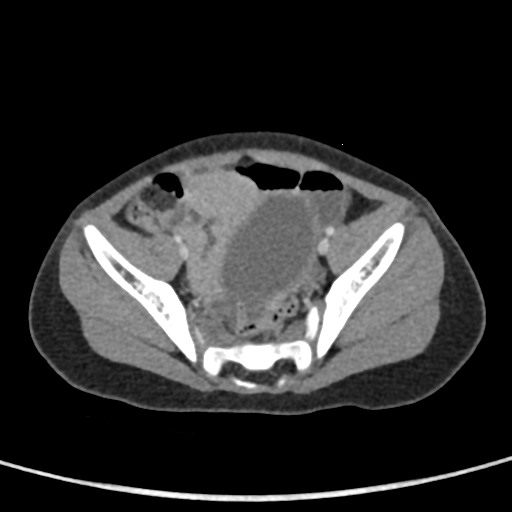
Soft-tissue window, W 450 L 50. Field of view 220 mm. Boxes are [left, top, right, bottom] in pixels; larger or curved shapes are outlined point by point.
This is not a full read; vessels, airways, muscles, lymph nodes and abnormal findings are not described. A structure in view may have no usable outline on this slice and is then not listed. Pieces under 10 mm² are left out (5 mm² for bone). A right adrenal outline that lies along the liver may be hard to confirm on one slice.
Pediatric CT, axial slice, girl, 3 years old, with contrast.
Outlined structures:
- Large intestine: outline 165,170 175,173 184,183 187,190 186,207 188,214 177,227 159,233 151,233 129,222 126,219 125,212 140,186 151,176; outline 287,294 293,294 298,299 298,307 295,314 287,317 276,327 265,329 252,335 240,336 236,333 237,302 243,302 250,307 260,305 265,310 272,311 281,305
- Small intestine: outline 256,161 335,174 348,190 346,213 339,223 323,230 317,243 312,210 301,193 277,189 261,195 222,247 216,267 218,289 205,296 196,295 188,278 188,251 177,231 189,216 189,191 183,178 187,174
- Gonads (ovaries): [206, 293, 235, 319]; [303, 261, 322, 283]
- Urinary bladder: outline 283,190 298,193 309,206 315,235 311,262 298,281 277,293 250,301 235,299 218,282 222,251 258,200
- Uterus and cervix: [264, 293, 283, 309]
- Bones: outline 88,225 94,226 134,267 172,288 186,315 188,331 194,344 195,361 180,349 145,307 102,267 86,238 84,229; outline 297,341 306,342 311,351 311,360 308,366 303,369 298,367 295,359 291,356 280,357 265,369 251,369 232,359 224,359 215,374 210,373 204,367 204,354 210,347 230,349 236,347 240,348 245,345 271,344 279,346 281,344; [307, 307, 318, 337]; outline 395,223 403,226 403,233 394,258 358,302 325,353 319,357 317,346 326,309 326,296 333,283
- Skin surface: outline 236,130 277,130 324,142 400,178 430,203 465,254 485,305 485,326 474,352 437,391 414,403 391,409 347,406 303,415 172,413 93,395 71,385 47,363 31,333 31,294 42,261 71,212 108,181 167,148 199,136